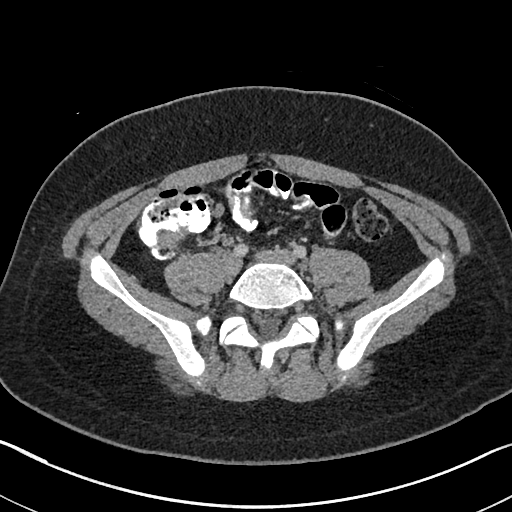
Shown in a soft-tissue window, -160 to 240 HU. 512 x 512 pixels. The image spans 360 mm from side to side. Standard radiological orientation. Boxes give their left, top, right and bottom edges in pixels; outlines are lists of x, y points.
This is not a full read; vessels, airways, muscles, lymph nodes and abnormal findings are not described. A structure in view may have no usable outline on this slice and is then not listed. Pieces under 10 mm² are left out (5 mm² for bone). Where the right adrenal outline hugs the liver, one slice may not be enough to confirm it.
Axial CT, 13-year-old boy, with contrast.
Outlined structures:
| Label | Position |
|---|---|
| Small bowel | outline (253, 167) (272, 168) (294, 181) (307, 180) (334, 186) (339, 191) (340, 203) (347, 210) (345, 226) (337, 236) (326, 241) (321, 237) (320, 213) (316, 208) (309, 211) (293, 209) (289, 199) (282, 199) (258, 188) (253, 191) (251, 199) (251, 205) (258, 216) (258, 224) (252, 231) (243, 230) (232, 219) (222, 189) (232, 177) |
| Large bowel | outline (191, 185) (203, 185) (204, 191) (213, 199) (210, 222) (203, 232) (188, 237) (177, 257) (170, 260) (156, 260) (138, 236) (136, 230) (138, 219) (147, 203) (159, 191); left=352, top=196, right=389, bottom=244 |
| Bone | outline (98, 255) (107, 263) (136, 301) (154, 312) (184, 323) (189, 328) (191, 343) (203, 360) (204, 367) (201, 373) (192, 375) (183, 369) (161, 330) (120, 297) (94, 280) (91, 276) (90, 265) (92, 259); left=196, top=317, right=210, bottom=334; left=220, top=317, right=257, bottom=346; outline (257, 264) (286, 266) (303, 282) (311, 297) (309, 299) (298, 299) (283, 307) (267, 308) (254, 307) (231, 297) (230, 292) (240, 277) (246, 270); outline (300, 317) (312, 317) (316, 321) (318, 327) (318, 334) (314, 341) (305, 341) (295, 345) (280, 347) (273, 353) (271, 365) (269, 367) (263, 365) (261, 363) (262, 347) (267, 343) (279, 341) (284, 338) (288, 334) (292, 325) (297, 322) (298, 318); outline (436, 258) (443, 266) (441, 280) (408, 304) (386, 317) (370, 338) (359, 360) (348, 369) (342, 369) (338, 365) (338, 357) (351, 339) (355, 323) (370, 312) (397, 299) (428, 264) |
| Body surface (skin) | outline (236, 86) (323, 90) (381, 102) (428, 127) (479, 175) (510, 221) (511, 228) (509, 395) (440, 431) (374, 453) (297, 465) (217, 465) (145, 455) (108, 445) (43, 417) (1, 387) (1, 277) (8, 267) (30, 205) (49, 174) (82, 141) (118, 118) (191, 94) |